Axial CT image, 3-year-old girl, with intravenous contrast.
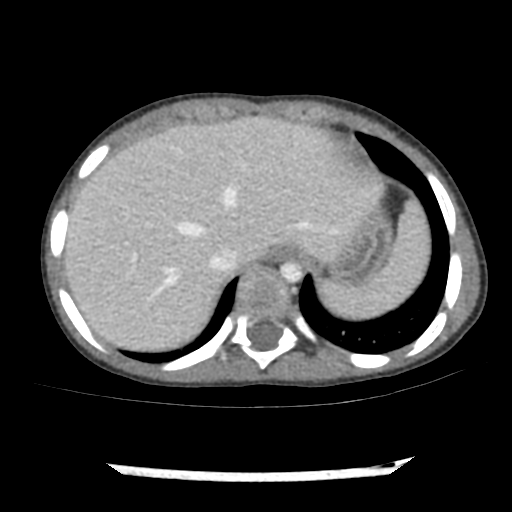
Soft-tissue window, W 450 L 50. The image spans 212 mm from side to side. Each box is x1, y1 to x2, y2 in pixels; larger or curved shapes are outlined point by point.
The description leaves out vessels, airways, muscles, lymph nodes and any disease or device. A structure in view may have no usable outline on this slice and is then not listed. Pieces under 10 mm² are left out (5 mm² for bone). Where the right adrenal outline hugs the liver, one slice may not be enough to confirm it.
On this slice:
The spinal canal is at x1=246 y1=317 x2=282 y2=348. Right lung at x1=132 y1=351 x2=180 y2=361; outline [231, 282, 233, 282, 235, 285, 233, 293, 233, 302, 228, 313, 223, 319, 221, 325, 217, 331, 204, 343, 194, 349, 186, 351, 185, 349, 192, 344, 207, 327, 216, 310, 224, 290]. The left lung is at outline [361, 134, 388, 144, 421, 173, 435, 197, 447, 233, 447, 274, 431, 320, 410, 341, 370, 353, 355, 349, 345, 327, 331, 339, 309, 323, 300, 306, 300, 292, 305, 281, 310, 280, 313, 297, 332, 320, 344, 324, 374, 322, 405, 306, 422, 287, 432, 264, 434, 234, 428, 212, 418, 194, 407, 183, 381, 168, 359, 139]. Esophagus: x1=271 y1=244 x2=303 y2=261. Liver: outline [242, 116, 268, 117, 328, 131, 353, 165, 378, 175, 382, 185, 378, 205, 333, 261, 317, 257, 298, 243, 280, 241, 263, 259, 240, 266, 221, 287, 201, 329, 184, 343, 160, 350, 132, 350, 110, 343, 83, 315, 66, 277, 67, 231, 80, 191, 100, 165, 139, 140, 179, 124, 217, 123]. Spleen: outline [412, 200, 423, 211, 429, 236, 427, 265, 414, 289, 395, 306, 366, 318, 344, 317, 327, 308, 320, 298, 318, 282, 326, 279, 357, 287, 372, 280, 390, 257, 400, 216]. The stomach is at outline [380, 207, 386, 210, 392, 230, 391, 249, 383, 265, 369, 280, 359, 284, 348, 284, 330, 277, 326, 272, 326, 266, 336, 262, 346, 252]. Bones: x1=50 y1=211 x2=68 y2=255; outline [60, 290, 66, 292, 71, 298, 88, 327, 92, 337, 101, 346, 103, 350, 91, 344, 75, 327, 61, 303, 59, 294]; x1=79 y1=146 x2=108 y2=177; outline [228, 317, 231, 319, 232, 327, 218, 348, 210, 357, 190, 366, 176, 370, 167, 370, 163, 368, 167, 364, 199, 349, 206, 344, 220, 330]; outline [241, 316, 245, 316, 247, 318, 245, 335, 250, 342, 248, 347, 251, 350, 256, 352, 264, 352, 275, 349, 279, 345, 279, 340, 283, 335, 285, 328, 289, 329, 295, 336, 296, 339, 294, 344, 289, 349, 273, 358, 263, 368, 260, 367, 258, 362, 244, 351, 240, 343, 232, 341, 232, 338, 235, 335, 238, 326, 237, 320]; x1=296 y1=317 x2=313 y2=338; x1=350 y1=354 x2=388 y2=368; outline [440, 313, 444, 313, 446, 318, 441, 331, 422, 350, 412, 355, 408, 355, 413, 349, 414, 344, 417, 340]; outline [429, 174, 434, 176, 443, 186, 452, 203, 455, 213, 455, 227, 453, 233, 451, 233, 447, 227, 442, 210, 428, 178]; x1=445 y1=254 x2=462 y2=308. The skin surface is at outline [198, 92, 332, 96, 373, 110, 421, 144, 443, 167, 459, 191, 485, 258, 485, 300, 479, 315, 464, 335, 437, 358, 408, 371, 368, 381, 313, 388, 167, 387, 114, 373, 84, 356, 58, 324, 42, 280, 41, 237, 54, 194, 80, 154, 111, 124, 152, 102].